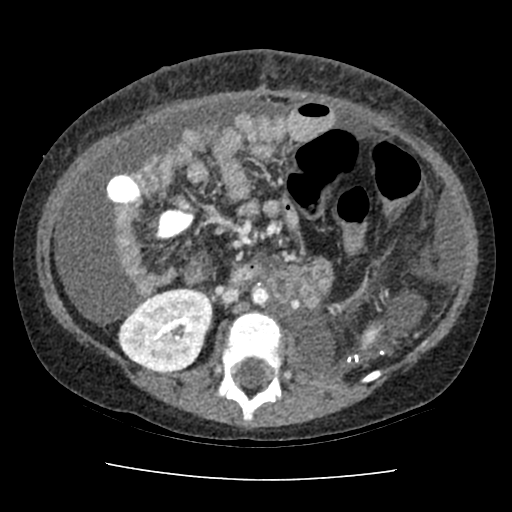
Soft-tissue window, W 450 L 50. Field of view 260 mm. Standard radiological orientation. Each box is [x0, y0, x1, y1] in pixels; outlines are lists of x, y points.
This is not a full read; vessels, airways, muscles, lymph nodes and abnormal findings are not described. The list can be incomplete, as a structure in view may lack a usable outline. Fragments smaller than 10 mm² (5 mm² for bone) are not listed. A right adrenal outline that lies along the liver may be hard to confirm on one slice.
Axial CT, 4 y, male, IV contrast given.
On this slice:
Vertebral canal at [241, 361, 264, 387]. Spleen at [359, 321, 385, 350]. Duodenum: outline 246,259 256,259 274,268 286,266 299,268 315,288 321,301 320,304 312,310 287,307 278,302 262,283 254,283 247,288 231,285 228,282 230,270 238,262. The small bowel is at outline 303,101 330,105 336,114 335,122 303,141 286,139 266,163 243,150 235,157 241,161 251,192 256,197 276,199 283,192 294,206 307,250 331,264 333,284 327,299 305,270 279,217 248,221 237,216 217,167 209,171 208,182 201,186 187,180 185,167 177,169 176,179 170,188 185,195 199,212 192,224 176,235 161,240 155,236 158,218 162,211 173,206 170,203 153,198 139,205 136,232 145,267 152,274 159,274 171,265 178,271 178,276 171,283 158,287 147,297 139,296 115,254 113,204 105,192 109,178 131,173 150,154 174,143 187,126 241,112 283,116. The large bowel is at [181, 250, 211, 286]; outline 335,126 352,130 361,141 357,166 351,175 342,179 340,186 343,188 354,182 365,184 372,203 363,252 356,257 344,251 342,230 328,207 318,219 305,219 284,187 285,173 294,164 292,154 295,148; outline 382,136 394,140 412,153 420,161 424,176 421,191 398,216 388,223 382,217 381,204 366,152 367,147. The right kidney is at outline 184,288 200,291 211,303 211,323 195,360 182,369 161,371 141,365 126,355 118,341 118,329 128,315 159,292. The bone is at outline 252,313 267,316 274,321 279,329 280,335 275,349 279,360 277,371 263,358 250,355 231,367 231,377 234,384 249,400 264,391 275,377 281,394 276,396 274,401 259,405 251,413 251,418 245,419 242,407 234,399 229,399 224,394 221,395 219,389 225,376 223,356 229,347 231,328 238,318; [363, 371, 379, 381]. The body surface (skin) is at outline 246,49 320,56 355,66 391,82 421,102 448,128 479,176 489,203 495,241 495,272 489,304 463,367 440,395 421,407 366,427 311,439 225,441 191,437 105,409 77,396 48,372 32,347 16,296 14,236 22,200 45,154 84,112 139,78 192,58.